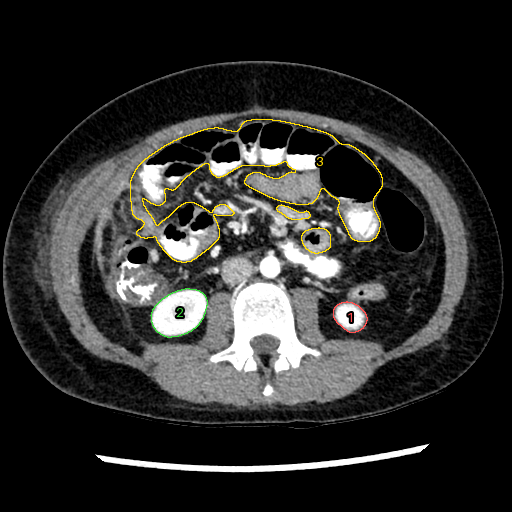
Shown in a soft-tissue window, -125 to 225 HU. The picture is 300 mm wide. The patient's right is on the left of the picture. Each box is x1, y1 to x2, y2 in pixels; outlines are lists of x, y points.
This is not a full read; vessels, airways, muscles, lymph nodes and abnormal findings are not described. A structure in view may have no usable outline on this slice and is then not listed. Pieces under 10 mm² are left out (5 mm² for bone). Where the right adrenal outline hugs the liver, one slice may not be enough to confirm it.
CT, axial slice, 10-year-old male, IV contrast given.
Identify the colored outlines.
1: left kidney
2: right kidney
3: small intestine
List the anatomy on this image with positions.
- Large intestine: outline [123, 234, 143, 240, 149, 245, 152, 266, 169, 281, 169, 292, 150, 305, 127, 306, 116, 297, 110, 287, 108, 270, 112, 246, 115, 240]; outline [287, 236, 295, 238, 301, 246, 311, 254, 328, 254, 343, 261, 345, 263, 345, 267, 342, 273, 335, 279, 322, 280, 289, 263, 272, 244, 272, 241]; x1=347 y1=282 x2=387 y2=300; outline [385, 185, 401, 190, 422, 210, 425, 216, 427, 230, 425, 239, 419, 250, 411, 255, 395, 252, 386, 238, 381, 218, 374, 204, 377, 195]; 27.3 cm²
- Small intestine: outline [251, 119, 280, 120, 314, 128, 364, 153, 382, 177, 382, 186, 373, 199, 380, 221, 376, 237, 370, 241, 352, 239, 339, 215, 338, 200, 323, 188, 312, 203, 295, 204, 269, 197, 244, 183, 252, 172, 273, 178, 294, 172, 285, 161, 270, 166, 242, 165, 220, 177, 213, 175, 205, 163, 175, 189, 166, 188, 162, 204, 155, 205, 142, 199, 157, 225, 185, 202, 194, 202, 210, 212, 215, 206, 225, 204, 234, 212, 232, 215, 213, 215, 219, 237, 191, 261, 176, 261, 162, 249, 154, 236, 144, 238, 137, 235, 136, 231, 144, 223, 131, 210, 130, 180, 137, 166, 180, 137, 214, 127, 236, 131, 244, 121]; outline [281, 204, 288, 206, 299, 212, 303, 212, 306, 210, 309, 212, 310, 216, 308, 218, 301, 219, 288, 218, 277, 211, 276, 207]; x1=301 y1=227 x2=330 y2=253; 66.9 cm²
- Right kidney: x1=150 y1=288 x2=207 y2=337; 7.2 cm²
- Left kidney: x1=333 y1=301 x2=367 y2=332; 2.8 cm²
- Bones: outline [256, 283, 282, 286, 281, 289, 291, 308, 295, 336, 301, 344, 315, 350, 318, 355, 305, 353, 300, 357, 296, 367, 290, 364, 287, 369, 277, 371, 275, 363, 280, 356, 277, 351, 280, 340, 277, 336, 264, 332, 253, 336, 249, 341, 253, 350, 251, 356, 256, 364, 255, 369, 245, 371, 242, 367, 239, 370, 227, 359, 215, 362, 210, 359, 233, 343, 233, 305, 242, 290]; x1=263 y1=385 x2=272 y2=395
- Skin surface: outline [243, 60, 318, 66, 386, 90, 432, 123, 473, 173, 497, 228, 503, 263, 503, 293, 497, 322, 486, 346, 472, 365, 442, 391, 387, 413, 339, 423, 289, 423, 260, 427, 184, 425, 108, 411, 67, 395, 50, 383, 23, 351, 1, 297, 1, 245, 16, 205, 41, 163, 82, 120, 117, 96, 173, 72]